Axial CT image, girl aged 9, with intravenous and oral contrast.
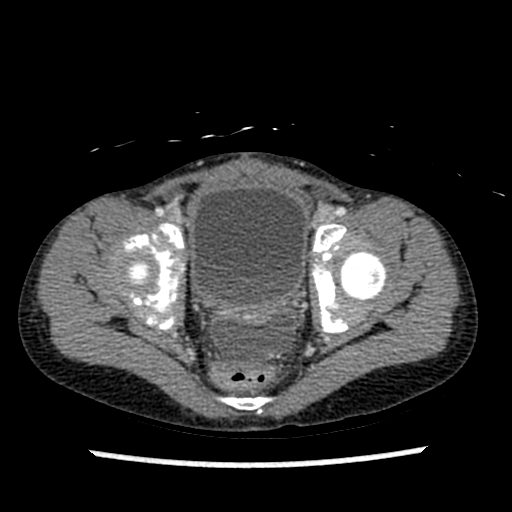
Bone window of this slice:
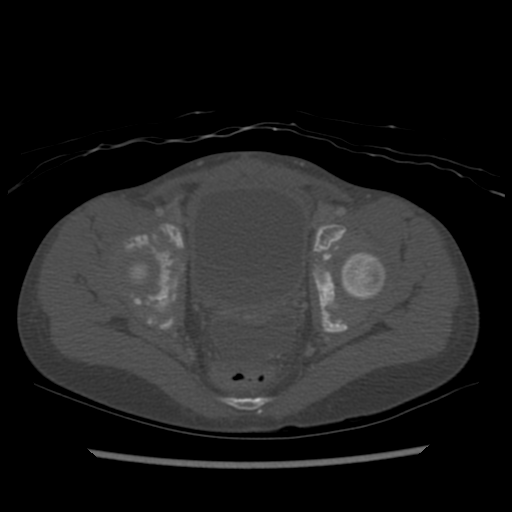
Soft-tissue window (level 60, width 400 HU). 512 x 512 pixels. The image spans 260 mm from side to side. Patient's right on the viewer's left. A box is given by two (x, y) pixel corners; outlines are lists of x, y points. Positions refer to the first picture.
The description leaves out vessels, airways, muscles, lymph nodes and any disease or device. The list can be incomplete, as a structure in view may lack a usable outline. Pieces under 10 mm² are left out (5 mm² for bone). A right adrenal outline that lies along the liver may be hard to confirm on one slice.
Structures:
| Structure | Location |
|---|---|
| Right femoral head | (129, 261)-(149, 283) |
| Urinary bladder | outline (232, 183) (279, 186) (299, 196) (305, 204) (308, 227) (303, 278) (296, 292) (277, 305) (253, 310) (217, 309) (201, 303) (192, 293) (190, 220) (194, 198) (206, 186) |
| Rectum | (209, 361)-(276, 393) |
| Left femoral head | (340, 252)-(385, 298) |
| Other bones | outline (143, 234) (147, 235) (149, 244) (153, 246) (158, 252) (168, 250) (170, 252) (169, 257) (174, 260) (168, 269) (171, 271) (169, 275) (171, 278) (175, 276) (177, 277) (177, 285) (174, 290) (176, 297) (166, 306) (163, 311) (154, 309) (145, 302) (148, 299) (148, 295) (154, 295) (159, 291) (157, 282) (159, 279) (160, 265) (152, 252) (152, 249) (148, 245) (143, 245) (140, 248) (134, 246) (129, 250) (127, 250) (125, 247) (125, 243) (128, 244) (130, 242) (130, 238); (159, 317)-(173, 329); (160, 223)-(183, 248); (221, 397)-(270, 409); outline (315, 265) (319, 266) (321, 269) (325, 269) (331, 274) (332, 281) (335, 286) (334, 302) (337, 305) (337, 307) (332, 308) (327, 306) (325, 308) (330, 314) (329, 317) (332, 321) (341, 319) (347, 325) (347, 329) (343, 331) (327, 332) (323, 329) (321, 322) (321, 310) (319, 305) (318, 291) (312, 273) (315, 269); outline (328, 224) (336, 224) (342, 226) (345, 228) (345, 231) (340, 239) (334, 242) (329, 247) (327, 251) (331, 254) (331, 257) (324, 261) (322, 258) (324, 252) (316, 252) (313, 250) (313, 247) (318, 228) (322, 225) |
| Skin surface | outline (248, 151) (298, 158) (352, 184) (393, 194) (424, 210) (446, 229) (469, 271) (478, 313) (473, 349) (449, 380) (420, 397) (372, 415) (315, 427) (229, 433) (181, 427) (121, 411) (61, 387) (38, 370) (20, 338) (18, 305) (28, 268) (51, 229) (73, 210) (103, 194) (143, 184) (198, 158) |